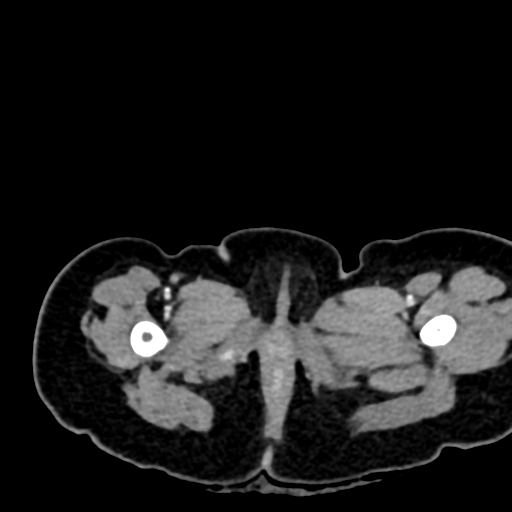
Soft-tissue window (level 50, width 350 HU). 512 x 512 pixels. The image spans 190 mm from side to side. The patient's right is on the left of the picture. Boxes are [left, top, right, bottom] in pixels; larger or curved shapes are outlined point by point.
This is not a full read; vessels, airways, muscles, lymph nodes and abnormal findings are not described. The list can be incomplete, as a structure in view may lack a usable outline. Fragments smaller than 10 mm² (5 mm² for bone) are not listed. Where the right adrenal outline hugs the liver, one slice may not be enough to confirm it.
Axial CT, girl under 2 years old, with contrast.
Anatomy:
Right proximal femur: [130, 321, 166, 356]; 1.4 cm². Left proximal femur at [420, 315, 455, 345]; 1.2 cm². The skin surface is at outline 261,227 304,232 347,254 380,240 434,228 469,228 510,237 510,437 477,447 455,449 411,471 377,475 342,485 303,485 288,479 270,479 261,474 240,487 208,489 127,463 71,431 54,417 36,388 32,344 42,301 56,275 77,254 99,242 125,236 179,248 210,242 238,230.